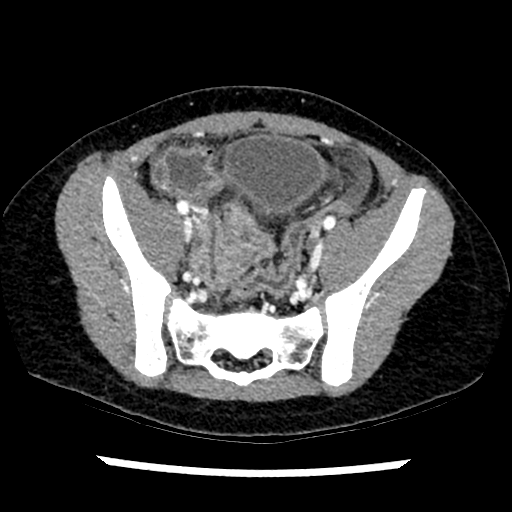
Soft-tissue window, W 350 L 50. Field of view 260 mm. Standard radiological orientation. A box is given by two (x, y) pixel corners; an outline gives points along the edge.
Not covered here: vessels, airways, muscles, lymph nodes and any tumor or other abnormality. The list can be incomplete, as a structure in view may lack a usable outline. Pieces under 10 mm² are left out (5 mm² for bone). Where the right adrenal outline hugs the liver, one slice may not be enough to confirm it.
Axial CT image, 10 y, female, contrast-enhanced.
Outlined structures:
Small intestine: outline (228, 198) (239, 199) (258, 222) (272, 231) (277, 248) (271, 257) (238, 275) (223, 292) (212, 294) (203, 280) (190, 270) (188, 255) (195, 227) (212, 208)
Large intestine: outline (182, 145) (206, 145) (214, 149) (213, 165) (221, 176) (222, 185) (213, 198) (203, 203) (192, 205) (184, 198) (167, 197) (156, 190) (150, 179) (149, 159) (151, 155) (160, 150); outline (307, 218) (310, 218) (312, 221) (301, 239) (303, 256) (297, 275) (290, 287) (281, 295) (265, 291) (249, 291) (242, 284) (240, 278) (255, 268) (260, 267) (270, 270) (278, 264) (285, 255) (284, 236) (286, 232) (296, 222)
Urinary bladder: outline (255, 134) (284, 135) (311, 146) (325, 166) (323, 180) (317, 189) (305, 200) (280, 212) (267, 211) (248, 197) (226, 176) (224, 153) (231, 143)
Rectum: outline (234, 282) (238, 282) (243, 285) (253, 295) (251, 297) (236, 302) (225, 302) (224, 298)
Bones: outline (108, 176) (115, 182) (143, 257) (170, 287) (164, 300) (160, 328) (166, 355) (165, 369) (154, 376) (143, 374) (135, 366) (136, 328) (131, 282) (127, 268) (110, 241) (103, 223) (102, 192); outline (176, 298) (194, 311) (214, 317) (249, 312) (283, 319) (316, 307) (323, 332) (309, 360) (299, 369) (282, 368) (267, 378) (239, 385) (214, 377) (201, 364) (179, 359) (168, 327) (170, 308) with a hole (219, 347) (239, 358) (247, 358) (267, 347) (273, 352) (273, 361) (251, 373) (229, 372) (209, 359); outline (414, 188) (425, 190) (415, 235) (407, 249) (376, 278) (366, 296) (354, 338) (351, 376) (337, 386) (329, 384) (322, 379) (322, 356) (328, 337) (325, 301) (332, 294) (354, 283) (373, 263)
Skin surface: outline (229, 85) (289, 87) (335, 100) (408, 143) (452, 183) (483, 222) (510, 270) (510, 299) (489, 358) (473, 383) (457, 393) (408, 411) (341, 429) (284, 437) (221, 437) (181, 431) (124, 413) (46, 383) (30, 371) (1, 300) (0, 240) (4, 209) (38, 170) (89, 132) (166, 98)